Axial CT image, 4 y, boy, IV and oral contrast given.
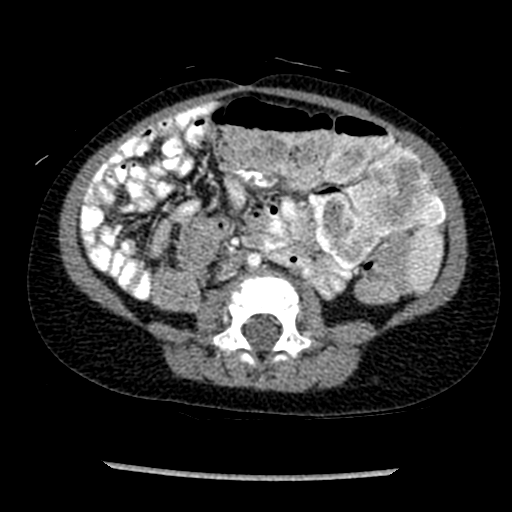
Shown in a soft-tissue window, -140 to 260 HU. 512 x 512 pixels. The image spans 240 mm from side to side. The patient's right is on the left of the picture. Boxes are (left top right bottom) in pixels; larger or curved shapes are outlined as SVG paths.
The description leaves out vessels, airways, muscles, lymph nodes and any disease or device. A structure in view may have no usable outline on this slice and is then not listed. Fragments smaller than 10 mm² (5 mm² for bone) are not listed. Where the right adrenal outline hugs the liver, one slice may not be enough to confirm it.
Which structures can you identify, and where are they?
| Organ or tissue | Where |
|---|---|
| Spinal canal | outline M260 318H269L273 320L277 326V337L275 341L271 346L262 349L255 347L250 342L245 329L247 324L251 320Z |
| Spleen | outline M425 226L435 230L441 237V256L431 285L426 291L418 294L410 284L408 276V262L412 239L414 235Z; about 3.9 cm² on this slice |
| Small intestine | outline M212 99L206 110L205 142L200 149L189 148L194 163L187 175L175 181L177 188L149 212L123 214L118 207L127 202L129 195L119 189L115 206L106 214L113 223L121 225L128 238L135 241L143 260L151 267L150 298L144 303L125 292L87 258L80 237L82 204L98 170L120 145L147 126Z; (171 201 199 222); outline M224 170H260L278 176V184L273 189L259 191L247 186L245 189L249 195L283 192L297 200L308 199L313 239L341 269L356 268L357 275L338 295L325 301L303 277L265 258L262 255L272 217L262 207H251V196L237 212L224 189L221 177Z; about 40.5 cm² on this slice |
| Large intestine | outline M165 220L171 221V233L168 250L166 255L162 259H155L152 257L150 252L151 242L158 225Z; outline M200 215L226 216L231 221L232 230L221 242L217 254L207 267L208 279L201 289L198 308L189 311L158 307L151 302L156 269L162 262L173 270L180 268L176 247L181 227L189 219Z; outline M254 89L333 106L367 118L387 128L417 157L441 200L445 214L438 223H420L410 238L406 258L410 292L380 303L364 301L354 294L356 284L363 276L362 267L374 251L393 234L415 228V225L392 231L359 263L343 266L316 239L310 196L340 193L341 186L326 183L313 189L291 192L281 189L283 178L274 171L219 166L210 133V108L226 94Z; outline M253 208L265 210L270 219V223L263 240V245L260 249L246 246L239 235L246 227V214Z; about 68.3 cm² on this slice |
| Skeleton | outline M255 276L281 278L293 288L297 295L298 311L294 320L295 329L310 343L294 356L285 350L273 348L283 333V326L272 313H254L240 326V332L248 343L249 349L228 350L214 343V337L223 333L232 324V315L228 307L233 302V293L241 290L240 285L245 280Z; (239 352 255 365); (274 355 286 361) |
| Outer skin contour | outline M283 72L305 73L342 82L385 100L432 131L461 162L485 209L499 268L497 320L480 359L453 386L407 408L380 415L328 419L230 412L139 399L106 389L74 372L52 353L40 336L32 318L27 292L28 257L34 226L42 202L59 172L103 127L169 86L200 78L247 84Z |